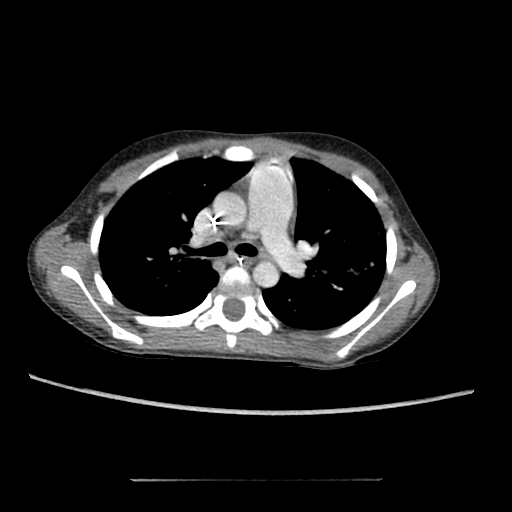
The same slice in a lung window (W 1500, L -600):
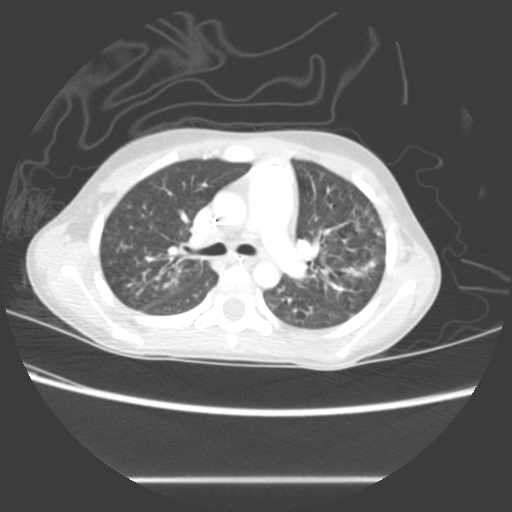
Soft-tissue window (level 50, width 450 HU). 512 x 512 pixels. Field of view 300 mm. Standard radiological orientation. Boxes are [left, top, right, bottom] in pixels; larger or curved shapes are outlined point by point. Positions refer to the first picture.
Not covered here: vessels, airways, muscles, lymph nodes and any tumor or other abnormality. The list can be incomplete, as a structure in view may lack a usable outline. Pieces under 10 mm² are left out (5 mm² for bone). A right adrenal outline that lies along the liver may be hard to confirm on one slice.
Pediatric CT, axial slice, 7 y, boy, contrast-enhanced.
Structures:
Spinal canal: [222, 298, 244, 320]. Right lung at outline 189,158 248,162 250,167 197,212 187,240 167,250 171,260 178,254 206,260 217,273 216,284 187,311 150,315 121,302 106,282 99,255 102,230 112,209 137,182 169,164; [186, 248, 204, 255]. Left lung: outline 294,158 316,162 353,183 373,204 385,232 385,269 377,290 367,304 346,321 323,329 306,329 285,323 270,310 262,294 272,288 283,274 303,278 307,262 320,249 316,240 311,243 295,237 298,190 291,164. The esophagus is at [227, 254, 253, 266]. Skeleton at outline 65,265 72,267 79,274 85,288 101,310 101,312 122,329 139,337 142,340 140,344 128,339 117,338 113,335 112,327 92,304 79,284 61,272 62,266; [90, 215, 103, 252]; [94, 274, 112, 304]; outline 209,294 211,294 211,304 201,311 197,315 198,317 213,307 216,296 222,295 225,297 222,304 222,313 226,319 236,322 245,313 245,303 241,298 250,295 257,303 258,296 260,295 271,316 276,321 277,326 270,322 270,332 263,334 251,327 246,327 238,332 229,332 217,323 199,329 195,325 196,318 189,324 179,327 150,326 140,323 136,319 137,316 164,317 184,314 200,305 with a hole 256,304 260,311 269,318 268,322 258,316 254,309; outline 173,152 175,152 177,156 176,159 155,168 142,177 139,176 153,163 168,156; [222, 266, 249, 284]; [226, 146, 252, 160]; [226, 334, 236, 347]; outline 377,298 379,299 379,301 374,311 361,325 350,332 337,337 328,336 360,313; outline 408,280 413,280 415,282 415,287 413,291 393,304 369,329 356,340 347,351 347,353 341,357 339,356 337,352 352,341 390,304 402,284; [352, 175, 377, 201]; [386, 228, 396, 272]. Outer skin contour: outline 187,129 233,133 318,132 344,138 369,152 391,175 437,260 437,290 425,312 389,347 351,365 333,369 283,361 125,355 102,347 66,323 41,299 32,284 27,262 32,242 121,149 148,136.